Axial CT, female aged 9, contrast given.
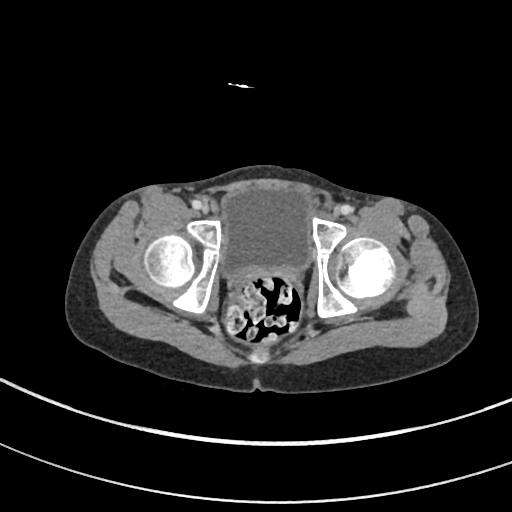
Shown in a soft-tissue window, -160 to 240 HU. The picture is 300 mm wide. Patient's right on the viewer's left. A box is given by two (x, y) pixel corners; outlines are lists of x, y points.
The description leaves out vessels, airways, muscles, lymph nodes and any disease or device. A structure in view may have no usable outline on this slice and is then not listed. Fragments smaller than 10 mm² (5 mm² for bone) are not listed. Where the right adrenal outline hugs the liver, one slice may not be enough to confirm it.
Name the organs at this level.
Urinary bladder, rectum, right femoral head and left femoral head.
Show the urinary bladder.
Outline (253, 186) (301, 188) (306, 192) (311, 204) (309, 231) (312, 242) (312, 258) (306, 269) (254, 267) (233, 275) (224, 274) (221, 266) (225, 232) (223, 199) (230, 192).
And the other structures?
Rectum: outline (268, 272) (286, 276) (299, 287) (303, 299) (302, 320) (299, 327) (281, 341) (270, 345) (247, 346) (231, 338) (223, 329) (224, 305) (228, 294) (239, 282)
Right femoral head: (144, 235)-(193, 287)
Left femoral head: outline (359, 237) (371, 237) (381, 242) (389, 250) (396, 267) (395, 279) (391, 286) (384, 292) (368, 298) (355, 298) (347, 295) (338, 287) (335, 277) (338, 256) (342, 246)
Other bones: outline (200, 220) (218, 222) (220, 239) (209, 298) (205, 308) (197, 313) (177, 307) (174, 302) (188, 290) (202, 270) (204, 252) (208, 246) (188, 229) (190, 223); outline (315, 218) (339, 224) (345, 230) (344, 236) (329, 253) (327, 275) (330, 283) (355, 307) (355, 310) (351, 313) (330, 317) (322, 317) (318, 313) (318, 250) (314, 241) (313, 227) (313, 220)
Skin surface: outline (263, 164) (306, 170) (347, 188) (399, 198) (433, 215) (457, 244) (475, 288) (478, 323) (467, 346) (431, 371) (383, 385) (331, 393) (238, 393) (179, 383) (135, 369) (92, 349) (74, 335) (66, 319) (64, 304) (72, 262) (86, 233) (112, 202) (144, 186) (200, 180) (236, 168)